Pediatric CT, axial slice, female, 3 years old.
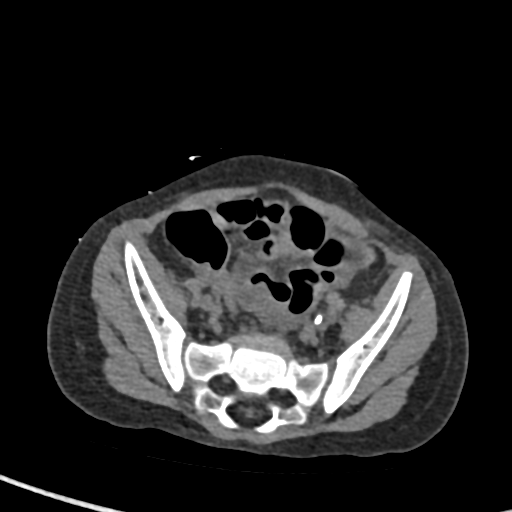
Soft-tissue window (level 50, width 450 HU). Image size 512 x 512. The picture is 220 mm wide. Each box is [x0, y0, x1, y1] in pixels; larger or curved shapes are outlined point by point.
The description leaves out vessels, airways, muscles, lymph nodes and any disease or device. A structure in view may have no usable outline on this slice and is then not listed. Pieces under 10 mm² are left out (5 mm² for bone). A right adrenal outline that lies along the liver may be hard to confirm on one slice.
Structures:
Small intestine: outline 244,196 274,197 301,204 369,244 375,250 376,258 361,268 342,289 325,288 321,272 312,266 307,256 282,256 245,271 229,271 230,240 208,208 217,202. Large intestine at outline 184,209 205,210 223,231 228,241 225,268 228,272 242,274 261,268 285,281 287,273 292,270 307,268 317,271 321,284 308,318 295,329 276,330 248,311 231,316 221,292 203,283 195,273 194,264 174,250 164,238 166,216. The bones are at outline 127,243 134,247 164,307 185,334 180,354 184,376 183,383 177,391 171,386 162,371 154,341 133,296 125,264; outline 191,343 203,346 227,343 233,353 239,348 269,352 281,357 287,367 292,361 302,367 325,364 327,376 318,397 305,409 305,419 301,424 286,430 276,428 260,432 257,428 273,416 273,403 289,408 298,402 297,397 286,387 271,386 263,393 243,391 228,372 213,374 206,381 208,388 219,396 235,397 224,409 235,424 235,427 228,427 212,411 205,409 201,412 196,407 196,382 191,378 185,361 185,353 with a hole 205,394 220,404 207,408 201,400; outline 405,271 411,273 410,285 395,327 347,399 328,413 324,408 324,397 332,382 337,359 375,323. The skin surface is at outline 240,155 286,158 336,172 421,240 447,269 465,318 467,369 451,415 440,430 421,445 400,453 372,457 258,455 211,447 162,431 127,428 102,421 75,405 59,387 48,358 47,324 62,270 84,233 118,206 202,166.